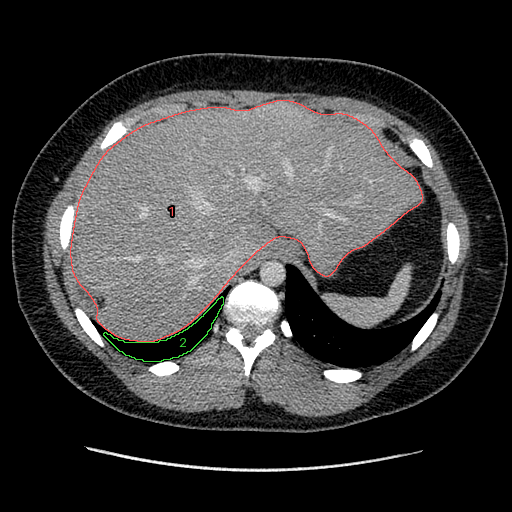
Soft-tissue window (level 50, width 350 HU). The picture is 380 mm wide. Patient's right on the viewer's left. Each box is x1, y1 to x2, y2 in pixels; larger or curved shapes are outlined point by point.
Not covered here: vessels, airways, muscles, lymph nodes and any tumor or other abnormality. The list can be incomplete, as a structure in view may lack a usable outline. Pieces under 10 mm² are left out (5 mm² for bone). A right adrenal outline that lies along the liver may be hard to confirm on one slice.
Transverse CT slice, female aged 14, with intravenous and oral contrast.
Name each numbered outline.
1: liver
2: right lung
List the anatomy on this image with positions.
[{"structure": "liver", "location": ["outline [276, 100, 293, 101, 321, 114, 347, 114, 365, 124, 387, 153, 415, 178, 421, 190, 421, 202, 367, 244, 349, 252, 328, 276, 312, 267, 299, 241, 279, 236, 258, 250, 213, 300, 180, 330, 154, 341, 137, 341, 118, 337, 105, 329, 96, 319, 96, 305, 74, 276, 70, 257, 78, 202, 99, 160, 126, 135, 150, 122, 200, 108, 248, 110]"]},
{"structure": "right lung", "location": ["outline [221, 296, 223, 297, 223, 304, 207, 334, 190, 351, 178, 357, 161, 361, 135, 359, 119, 351, 103, 335, 106, 332, 114, 338, 125, 342, 157, 342, 159, 340, 165, 340, 194, 323]"]},
{"structure": "spinal canal", "location": ["x1=241 y1=324 x2=259 y2=341"]},
{"structure": "esophagus", "location": ["x1=260 y1=239 x2=301 y2=259"]},
{"structure": "left lung", "location": ["outline [288, 266, 300, 273, 334, 315, 360, 330, 392, 328, 416, 317, 433, 300, 436, 303, 411, 340, 388, 359, 355, 367, 337, 365, 307, 351, 292, 331, 286, 316]"]},
{"structure": "spleen", "location": ["outline [408, 265, 411, 270, 411, 276, 400, 305, 390, 316, 373, 325, 364, 326, 349, 321, 337, 313, 322, 297, 324, 292, 354, 297, 385, 296, 398, 271]"]},
{"structure": "skeleton", "location": ["x1=59 y1=206 x2=74 y2=247", "outline [77, 309, 81, 310, 87, 316, 99, 335, 102, 345, 95, 342, 84, 330, 76, 315, 75, 311]", "outline [118, 122, 121, 123, 122, 126, 125, 128, 125, 132, 113, 143, 103, 148, 101, 146, 102, 142, 113, 125]", "x1=150 y1=362 x2=178 y2=376", "outline [231, 328, 234, 328, 239, 331, 238, 332, 242, 336, 242, 345, 246, 347, 253, 347, 256, 344, 256, 338, 266, 330, 269, 330, 274, 335, 273, 341, 262, 349, 255, 357, 251, 364, 249, 373, 247, 375, 245, 374, 244, 359, 241, 353, 234, 345, 227, 340, 226, 334]", "x1=228 y1=281 x2=278 y2=310", "x1=281 y1=321 x2=291 y2=335", "x1=324 y1=369 x2=360 y2=383", "outline [414, 139, 421, 140, 426, 146, 430, 154, 432, 162, 431, 166, 426, 165, 412, 149, 410, 144]", "outline [434, 314, 437, 317, 432, 330, 427, 337, 415, 349, 413, 349, 412, 344, 414, 338, 428, 319]", "x1=447 y1=224 x2=459 y2=261"]},
{"structure": "outer skin contour", "location": ["outline [212, 52, 335, 58, 379, 66, 425, 89, 460, 125, 497, 196, 509, 240, 510, 262, 499, 308, 485, 340, 462, 371, 439, 392, 407, 409, 333, 431, 196, 431, 144, 421, 96, 401, 74, 386, 43, 351, 20, 308, 12, 265, 14, 207, 33, 161, 62, 123, 109, 82, 151, 62]"]}]